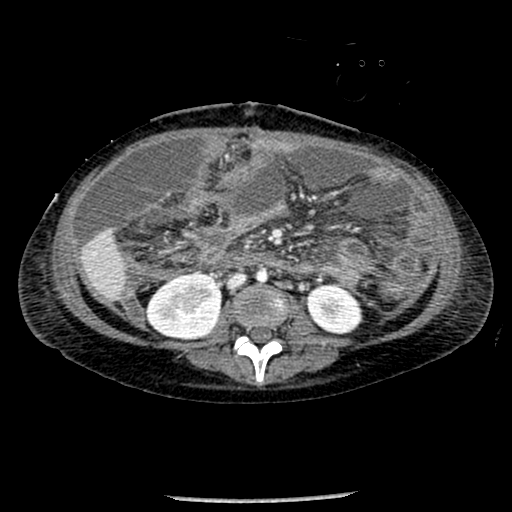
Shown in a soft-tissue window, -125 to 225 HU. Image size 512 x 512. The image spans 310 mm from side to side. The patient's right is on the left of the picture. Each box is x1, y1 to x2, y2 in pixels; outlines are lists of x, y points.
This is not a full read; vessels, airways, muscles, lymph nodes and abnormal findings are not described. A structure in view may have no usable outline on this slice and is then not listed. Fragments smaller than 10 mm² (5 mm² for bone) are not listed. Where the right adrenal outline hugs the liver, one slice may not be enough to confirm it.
Axial CT image, female, 8 years old, with intravenous contrast.
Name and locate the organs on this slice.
The liver is at outline [108, 228, 111, 228, 113, 231, 115, 243, 124, 263, 124, 287, 121, 295, 116, 300, 110, 300, 104, 297, 93, 287, 84, 271, 81, 257, 84, 244]; 8.3 cm². Duodenum: outline [233, 252, 257, 252, 266, 253, 269, 255, 266, 260, 260, 263, 252, 265, 243, 265, 232, 268, 221, 267, 220, 263, 223, 257]; 2.3 cm². Right kidney at outline [191, 273, 211, 277, 219, 288, 221, 302, 217, 320, 212, 329, 201, 337, 178, 338, 166, 335, 149, 322, 148, 304, 157, 290, 166, 282]; 14.2 cm². Left kidney: outline [323, 284, 334, 285, 346, 290, 359, 303, 361, 319, 351, 331, 346, 333, 333, 333, 321, 328, 312, 318, 307, 305, 308, 295, 313, 288]; 7.7 cm². The bones are at outline [241, 337, 246, 337, 247, 340, 255, 346, 259, 352, 265, 345, 272, 341, 276, 341, 281, 346, 281, 349, 277, 353, 272, 354, 268, 358, 265, 364, 263, 378, 261, 381, 258, 381, 256, 378, 256, 370, 252, 359, 247, 355, 239, 354, 237, 352, 235, 344, 236, 341]. The skin surface is at outline [227, 102, 262, 102, 309, 112, 390, 140, 427, 165, 464, 208, 489, 256, 493, 293, 489, 313, 480, 330, 449, 354, 405, 373, 345, 393, 286, 403, 206, 403, 164, 397, 103, 377, 42, 342, 31, 331, 22, 314, 18, 274, 26, 244, 56, 193, 88, 158, 120, 135, 168, 112].